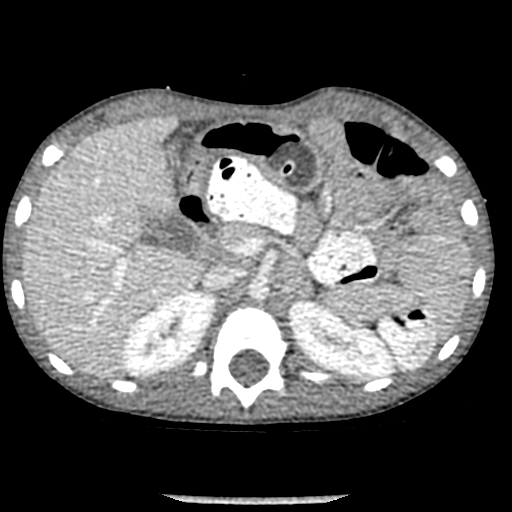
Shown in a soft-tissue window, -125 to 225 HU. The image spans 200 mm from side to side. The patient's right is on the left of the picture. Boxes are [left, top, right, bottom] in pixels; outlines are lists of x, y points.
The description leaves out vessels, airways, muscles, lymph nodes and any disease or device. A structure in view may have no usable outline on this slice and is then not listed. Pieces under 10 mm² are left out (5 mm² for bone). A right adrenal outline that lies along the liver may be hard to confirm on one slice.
Transverse CT slice, 3-year-old male, IV and oral contrast given.
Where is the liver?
Outline 154,116 176,116 179,119 164,139 173,184 173,207 170,211 143,213 135,229 135,243 141,250 193,260 201,265 202,270 196,285 169,295 128,325 119,352 125,377 105,380 68,364 36,328 24,290 24,237 46,177 77,143 104,128; about 44.4 cm² on this slice.
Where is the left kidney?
Outline 297,299 321,306 351,328 367,328 372,331 393,358 394,371 383,377 360,379 341,375 314,362 299,347 290,327 288,309; about 7.8 cm² on this slice.
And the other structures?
Spinal canal: outline 243,350 253,350 258,352 264,358 267,366 265,375 256,383 250,385 243,385 239,383 232,376 229,370 230,360 235,354
Gallbladder: outline 153,212 175,214 185,218 193,225 197,232 197,241 189,256 183,257 165,251 142,248 138,245 137,231 140,221 145,215; about 3.3 cm² on this slice
Spleen: outline 411,235 456,238 470,247 472,279 469,295 455,327 441,344 436,320 421,301 403,301 371,321 356,321 341,316 317,299 319,294 328,290 381,283 398,285 398,256 405,239; about 12.0 cm² on this slice
Stomach: outline 234,118 266,119 303,131 325,159 324,174 318,185 307,193 293,192 272,179 249,157 240,153 221,153 210,161 199,189 183,188 180,174 196,136 207,126; about 10.4 cm² on this slice
Pancreas: outline 228,223 244,224 263,228 267,230 267,233 261,237 242,241 230,247 225,247 222,244 222,229 224,225; about 1.2 cm² on this slice
Duodenum: outline 182,190 202,192 205,207 221,223 219,235 220,245 230,253 243,256 245,260 242,263 238,265 227,265 203,258 195,258 193,256 198,245 200,234 195,224 181,215 176,209 176,200; outline 282,255 287,255 293,258 301,265 307,273 312,282 311,297 306,297 295,291 288,289 274,279 273,275 276,263; about 4.9 cm² on this slice
Small intestine: outline 328,109 371,117 422,148 445,183 467,237 438,232 407,233 397,250 394,280 381,279 383,272 378,252 363,228 324,225 308,252 299,251 292,239 301,204 320,188 328,171 326,155 306,129 305,122 314,113; about 23.9 cm² on this slice
Large intestine: outline 220,155 247,158 271,181 299,198 297,217 290,237 260,225 224,220 209,209 205,197 206,181 215,159; outline 329,227 363,232 367,235 381,269 374,282 329,288 321,285 312,276 306,265 306,258 322,231; outline 410,302 423,305 430,313 435,324 436,343 431,356 421,368 402,372 398,369 396,357 378,333 377,323 394,307; about 17.7 cm² on this slice
Right kidney: outline 195,289 209,292 216,304 209,325 192,355 167,371 143,376 127,373 122,362 122,349 131,325 169,298; about 8.4 cm² on this slice
Skeleton: [11, 280, 24, 307]; [15, 197, 31, 225]; [42, 145, 62, 165]; [49, 354, 72, 374]; [113, 381, 135, 392]; [194, 362, 206, 375]; outline 238,309 258,309 268,314 280,332 280,339 286,344 277,367 283,381 282,387 278,390 263,389 246,407 227,386 223,386 215,395 212,392 211,380 214,347 218,334 229,315 with a hole 246,347 256,349 270,363 267,375 249,388 241,386 228,370 231,357; [302, 372, 327, 381]; [365, 377, 390, 391]; [435, 156, 456, 176]; [438, 336, 458, 359]; [461, 200, 477, 225]; [473, 269, 485, 296]
Outer skin contour: outline 333,86 375,92 414,112 457,151 483,197 494,247 491,293 471,347 447,376 407,403 370,417 315,424 234,426 167,422 107,411 78,398 40,368 20,340 1,302 1,298 5,298 1,281 4,222 1,215 28,161 52,130 95,102 136,89 167,88 225,102 259,105